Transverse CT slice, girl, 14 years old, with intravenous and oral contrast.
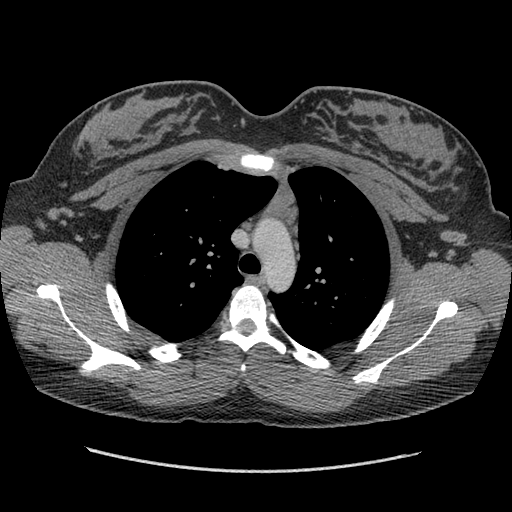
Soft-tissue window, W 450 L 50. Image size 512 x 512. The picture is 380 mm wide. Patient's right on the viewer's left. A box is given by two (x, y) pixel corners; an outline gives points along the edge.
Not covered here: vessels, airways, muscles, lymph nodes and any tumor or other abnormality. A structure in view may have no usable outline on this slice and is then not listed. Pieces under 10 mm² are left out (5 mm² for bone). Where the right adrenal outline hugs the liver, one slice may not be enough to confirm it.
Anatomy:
The right breast is at outline (192, 83) (212, 86) (231, 99) (250, 122) (247, 133) (244, 136) (202, 136) (177, 141) (136, 155) (73, 189) (53, 191) (41, 186) (38, 175) (44, 159) (61, 133) (78, 117) (124, 92) (149, 86). The right lung is at outline (193, 162) (208, 162) (224, 172) (232, 170) (253, 176) (255, 211) (239, 222) (229, 235) (229, 241) (236, 250) (237, 271) (242, 281) (231, 290) (225, 304) (206, 329) (192, 337) (171, 341) (128, 314) (118, 291) (116, 262) (126, 225) (136, 207) (157, 184) with a hole (199, 235) (204, 240) (201, 245) (197, 243) with a hole (192, 257) (196, 261) (189, 266) (187, 264). Vertebral canal at outline (246, 319) (251, 321) (254, 327) (251, 332) (242, 333) (239, 330) (239, 324) (241, 321). The esophagus is at outline (260, 274) (264, 276) (265, 281) (258, 284) (245, 284) (245, 280) (248, 275). The thymus is at outline (282, 181) (284, 181) (290, 191) (293, 200) (289, 206) (279, 213) (270, 214) (268, 211) (269, 206) (279, 184). Left lung at outline (315, 166) (336, 172) (365, 197) (381, 223) (389, 257) (387, 286) (374, 317) (354, 337) (320, 349) (311, 349) (291, 336) (282, 326) (274, 308) (275, 295) (283, 294) (292, 286) (301, 257) (298, 235) (300, 208) (288, 177) with a hole (317, 265) (322, 268) (320, 274) (313, 271) with a hole (317, 277) (324, 277) (326, 283) (316, 283). Left breast at outline (325, 88) (395, 98) (446, 123) (463, 137) (483, 166) (487, 184) (484, 203) (475, 209) (442, 207) (378, 163) (338, 149) (285, 139) (279, 126) (283, 116) (308, 92). Bone: outline (48, 284) (55, 284) (58, 286) (57, 289) (64, 313) (75, 328) (102, 347) (130, 358) (138, 364) (140, 368) (135, 369) (130, 365) (108, 363) (96, 369) (83, 371) (84, 369) (82, 366) (91, 357) (92, 349) (90, 345) (66, 321) (58, 304) (54, 300) (51, 298) (41, 298) (37, 296) (38, 294) (36, 290) (41, 285); outline (108, 285) (115, 290) (121, 302) (128, 328) (127, 330) (123, 329) (118, 324) (109, 307) (106, 293) (106, 287); outline (165, 344) (174, 345) (176, 352) (179, 354) (177, 359) (174, 359) (169, 362) (162, 362) (150, 353) (150, 351) (153, 348) (160, 347); outline (244, 286) (253, 286) (260, 292) (265, 304) (267, 332) (282, 343) (286, 350) (283, 353) (264, 341) (259, 341) (244, 350) (236, 343) (227, 339) (221, 340) (219, 338) (224, 332) (234, 329) (237, 330) (239, 334) (247, 337) (257, 329) (250, 318) (242, 319) (234, 327) (229, 320) (232, 300) (236, 293); outline (248, 154) (270, 157) (273, 160) (271, 167) (268, 170) (264, 170) (260, 168) (253, 168) (243, 165) (241, 159) (243, 156); (241, 365)-(245, 369); (270, 314)-(276, 322); outline (292, 340) (324, 358) (328, 362) (327, 367) (313, 368) (297, 359) (294, 356) (294, 353) (298, 350) (292, 342); outline (389, 358) (392, 359) (381, 370) (376, 382) (361, 381) (357, 383) (353, 378) (359, 373) (368, 370); outline (390, 302) (392, 304) (392, 309) (383, 328) (369, 345) (358, 352) (356, 351) (360, 340) (366, 332) (366, 330) (382, 308); outline (443, 301) (453, 302) (458, 308) (456, 313) (450, 317) (445, 317) (438, 320) (433, 325) (424, 339) (417, 345) (404, 353) (396, 355) (414, 344) (424, 335) (435, 319) (439, 305). Body surface (skin) at outline (169, 80) (210, 82) (260, 115) (280, 110) (304, 91) (317, 86) (375, 90) (414, 102) (439, 115) (463, 134) (485, 166) (493, 202) (510, 222) (511, 239) (509, 298) (491, 354) (470, 392) (450, 403) (409, 417) (361, 425) (308, 428) (262, 423) (142, 421) (66, 403) (44, 393) (36, 385) (18, 349) (1, 294) (1, 217) (10, 189) (34, 171) (57, 134) (81, 112) (122, 90).